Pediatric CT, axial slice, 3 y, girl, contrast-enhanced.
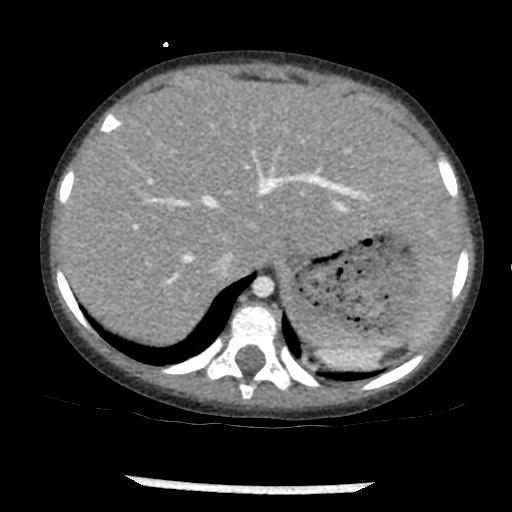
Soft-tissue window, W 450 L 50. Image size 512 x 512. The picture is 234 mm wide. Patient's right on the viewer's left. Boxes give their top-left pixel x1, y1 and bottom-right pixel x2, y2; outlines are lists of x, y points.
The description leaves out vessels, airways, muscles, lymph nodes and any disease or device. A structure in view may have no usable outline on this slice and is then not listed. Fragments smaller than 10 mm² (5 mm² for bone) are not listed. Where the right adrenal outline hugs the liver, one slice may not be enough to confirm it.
Outlined structures:
- Right lung: outline [248, 277, 251, 280, 236, 295, 231, 304, 227, 320, 215, 338, 206, 347, 180, 361, 162, 365, 141, 361, 115, 347, 102, 334, 103, 331, 120, 340, 146, 348, 164, 350, 177, 346, 187, 340, 201, 324, 221, 292]
- Left lung: x1=283 y1=324 x2=298 y2=352; x1=341 y1=374 x2=358 y2=378
- Esophagus: x1=273 y1=241 x2=296 y2=263
- Liver: outline [222, 80, 298, 84, 349, 96, 399, 124, 430, 154, 453, 203, 458, 243, 453, 283, 447, 301, 434, 329, 419, 347, 413, 351, 408, 349, 420, 294, 418, 262, 407, 240, 386, 228, 363, 231, 302, 257, 291, 239, 277, 240, 267, 260, 219, 284, 209, 294, 188, 332, 170, 344, 152, 344, 121, 335, 99, 321, 82, 303, 64, 268, 60, 228, 63, 211, 86, 150, 95, 139, 115, 129, 142, 98, 172, 86]
- Spleen: x1=314 y1=346 x2=384 y2=370
- Stomach: outline [377, 230, 399, 236, 415, 263, 418, 294, 409, 337, 399, 347, 364, 345, 333, 348, 304, 342, 286, 312, 282, 296, 285, 278, 305, 258]
- Bones: outline [58, 272, 60, 272, 65, 278, 86, 326, 80, 322, 75, 316, 61, 294, 57, 281]; x1=59 y1=172 x2=74 y2=202; x1=101 y1=114 x2=119 y2=131; outline [218, 339, 221, 342, 221, 346, 203, 367, 181, 374, 167, 373, 164, 371, 172, 366, 185, 362, 199, 355]; outline [257, 306, 265, 309, 275, 322, 271, 342, 275, 357, 281, 367, 286, 372, 288, 370, 281, 356, 282, 349, 285, 347, 293, 360, 317, 383, 316, 386, 306, 385, 291, 376, 284, 389, 268, 379, 254, 379, 265, 365, 266, 360, 261, 349, 251, 343, 241, 347, 234, 356, 241, 376, 226, 374, 212, 379, 208, 375, 211, 363, 226, 350, 233, 337, 232, 323, 236, 315, 244, 308]; x1=240 y1=384 x2=253 y2=398; outline [418, 356, 421, 356, 421, 359, 405, 375, 382, 386, 371, 389, 364, 389, 364, 386, 373, 380]; x1=439 y1=161 x2=457 y2=195; x1=452 y1=252 x2=468 y2=297
- Skin surface: outline [228, 50, 304, 54, 350, 66, 395, 84, 413, 97, 431, 117, 467, 175, 477, 204, 483, 238, 481, 280, 473, 308, 459, 338, 443, 361, 417, 385, 375, 408, 343, 417, 301, 421, 240, 419, 185, 411, 137, 393, 103, 374, 73, 346, 52, 312, 42, 280, 40, 226, 51, 177, 75, 133, 101, 103, 144, 70, 172, 58]